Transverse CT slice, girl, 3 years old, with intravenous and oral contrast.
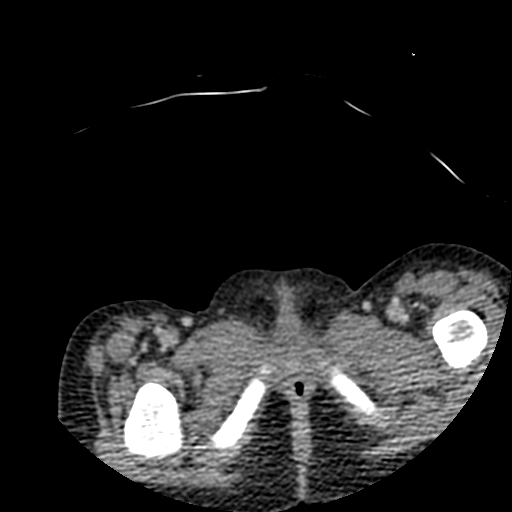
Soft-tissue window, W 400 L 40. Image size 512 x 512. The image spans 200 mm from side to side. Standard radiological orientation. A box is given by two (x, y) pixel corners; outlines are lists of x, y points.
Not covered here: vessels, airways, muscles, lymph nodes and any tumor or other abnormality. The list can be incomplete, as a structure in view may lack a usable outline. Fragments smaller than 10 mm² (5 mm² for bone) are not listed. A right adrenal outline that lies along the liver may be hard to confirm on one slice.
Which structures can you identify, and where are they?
The rectum is at (287, 373)-(309, 409). Right proximal femur: outline (148, 383) (163, 387) (173, 396) (179, 415) (181, 445) (175, 453) (160, 459) (136, 455) (129, 450) (124, 440) (125, 421) (138, 391); about 5.3 cm² on this slice. The left proximal femur is at outline (459, 310) (472, 312) (481, 320) (485, 327) (486, 340) (480, 352) (469, 364) (464, 367) (453, 368) (445, 360) (437, 345) (432, 328) (437, 321); about 3.5 cm² on this slice. The other bones are at outline (254, 379) (257, 379) (263, 384) (264, 391) (259, 398) (252, 416) (246, 422) (244, 428) (245, 430) (233, 445) (216, 447) (212, 438) (233, 412) (242, 395); outline (339, 374) (345, 376) (353, 382) (371, 402) (374, 408) (370, 412) (362, 410) (359, 406) (347, 400) (347, 397) (336, 388) (332, 382) (332, 379). Outer skin contour: outline (428, 244) (467, 246) (509, 267) (506, 305) (510, 309) (479, 380) (455, 416) (418, 453) (364, 487) (312, 507) (279, 511) (232, 511) (213, 506) (198, 508) (121, 473) (93, 453) (62, 419) (58, 407) (58, 380) (64, 352) (76, 327) (99, 308) (128, 300) (153, 300) (192, 308) (207, 300) (231, 276) (263, 268) (311, 268) (347, 280) (361, 280) (402, 254).